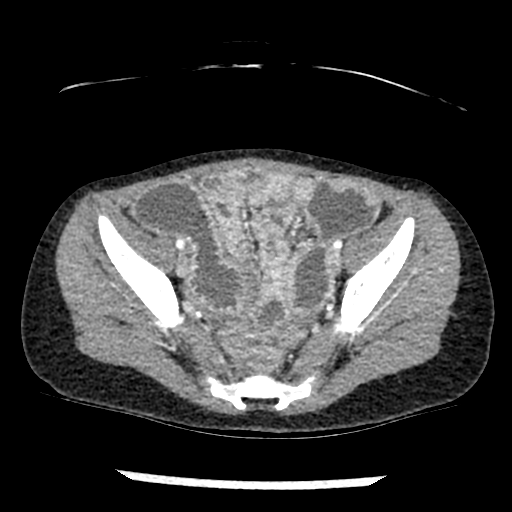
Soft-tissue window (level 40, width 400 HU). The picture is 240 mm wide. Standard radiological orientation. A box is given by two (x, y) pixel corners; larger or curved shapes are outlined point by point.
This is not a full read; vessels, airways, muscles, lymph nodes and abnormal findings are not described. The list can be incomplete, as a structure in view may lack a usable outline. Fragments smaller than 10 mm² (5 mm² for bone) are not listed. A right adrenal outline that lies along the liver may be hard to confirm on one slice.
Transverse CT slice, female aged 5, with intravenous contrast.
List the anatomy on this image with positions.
- Small bowel: outline (238, 167) (308, 177) (344, 178) (366, 186) (379, 196) (381, 209) (370, 226) (329, 243) (334, 286) (329, 299) (318, 312) (265, 325) (201, 307) (188, 291) (189, 245) (177, 237) (148, 230) (132, 214) (131, 205) (135, 197) (152, 184) (173, 178) (196, 183) (207, 174)
- Large bowel: outline (289, 319) (302, 321) (306, 326) (306, 335) (299, 344) (289, 348) (280, 357) (250, 358) (233, 356) (223, 349) (218, 340) (218, 332) (229, 322) (244, 321) (261, 326) (274, 326)
- Rectum: (233, 358)-(281, 372)
- Bone: outline (101, 215) (110, 221) (125, 242) (140, 257) (163, 272) (169, 280) (178, 304) (176, 324) (173, 327) (166, 326) (152, 313) (112, 263) (99, 231) (98, 218); outline (257, 375) (266, 376) (277, 383) (289, 386) (298, 386) (309, 377) (313, 377) (313, 379) (309, 383) (311, 386) (309, 395) (291, 401) (283, 409) (277, 409) (275, 407) (279, 402) (278, 397) (249, 397) (243, 395) (240, 399) (245, 407) (243, 409) (238, 409) (230, 401) (213, 395) (210, 390) (211, 384) (207, 380) (210, 377) (222, 385) (228, 386) (244, 382) (247, 378); outline (408, 217) (414, 221) (414, 231) (410, 249) (401, 268) (353, 334) (347, 331) (342, 332) (341, 306) (348, 281) (388, 245)
- Body surface (skin): outline (242, 148) (293, 150) (412, 178) (429, 185) (452, 204) (479, 246) (493, 297) (488, 356) (481, 373) (464, 393) (442, 405) (382, 425) (307, 433) (262, 433) (179, 428) (77, 403) (57, 393) (38, 376) (26, 357) (22, 343) (22, 303) (34, 253) (61, 204) (73, 192) (96, 180) (192, 154)